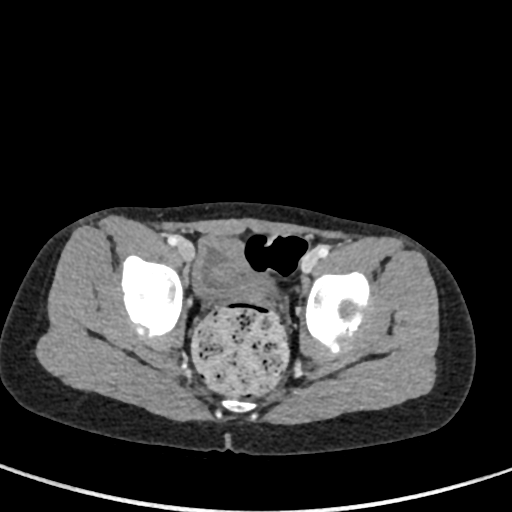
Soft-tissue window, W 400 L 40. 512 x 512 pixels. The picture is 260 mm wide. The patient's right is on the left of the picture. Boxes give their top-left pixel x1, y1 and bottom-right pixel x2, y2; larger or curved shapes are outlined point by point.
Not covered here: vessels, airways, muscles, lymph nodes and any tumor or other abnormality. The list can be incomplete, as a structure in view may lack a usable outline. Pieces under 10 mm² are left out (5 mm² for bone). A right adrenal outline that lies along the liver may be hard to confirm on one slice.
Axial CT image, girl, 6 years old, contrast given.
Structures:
Rectum: outline [226, 302, 247, 302, 269, 308, 285, 327, 289, 341, 288, 364, 278, 384, 264, 395, 242, 398, 218, 393, 205, 383, 192, 361, 191, 344, 198, 323, 209, 310]
Bladder: outline [204, 235, 234, 238, 241, 241, 243, 258, 251, 270, 249, 284, 243, 293, 228, 298, 203, 298, 195, 295, 192, 289, 192, 272, 199, 250, 198, 240]
Uterus with cervix: outline [256, 274, 267, 275, 271, 277, 276, 284, 276, 299, 271, 307, 238, 299, 248, 290, 252, 277]
Large bowel: outline [255, 232, 298, 234, 307, 239, 309, 249, 292, 276, 285, 278, 275, 273, 253, 272, 245, 259, 243, 242, 249, 234]
Bone: outline [132, 255, 144, 261, 171, 268, 179, 279, 182, 289, 179, 315, 173, 327, 160, 335, 150, 336, 149, 329, 133, 322, 126, 309, 122, 289, 123, 264]; x1=223 y1=400 x2=254 y2=410; outline [353, 272, 360, 273, 367, 282, 369, 289, 367, 302, 365, 305, 359, 305, 351, 299, 345, 298, 338, 304, 337, 312, 342, 320, 350, 321, 358, 313, 361, 317, 356, 329, 349, 337, 338, 335, 335, 338, 334, 341, 339, 349, 334, 352, 313, 336, 308, 329, 306, 322, 308, 298, 314, 283, 322, 276, 326, 274, 345, 275]
Body surface (skin): outline [208, 202, 278, 204, 376, 224, 409, 236, 433, 253, 459, 287, 474, 332, 473, 378, 456, 413, 440, 428, 402, 441, 328, 453, 261, 456, 189, 451, 97, 435, 32, 413, 1, 388, 1, 321, 26, 272, 51, 237, 76, 220, 108, 208, 168, 207]